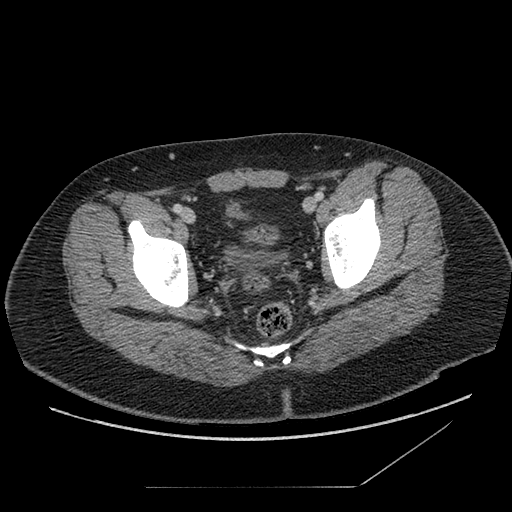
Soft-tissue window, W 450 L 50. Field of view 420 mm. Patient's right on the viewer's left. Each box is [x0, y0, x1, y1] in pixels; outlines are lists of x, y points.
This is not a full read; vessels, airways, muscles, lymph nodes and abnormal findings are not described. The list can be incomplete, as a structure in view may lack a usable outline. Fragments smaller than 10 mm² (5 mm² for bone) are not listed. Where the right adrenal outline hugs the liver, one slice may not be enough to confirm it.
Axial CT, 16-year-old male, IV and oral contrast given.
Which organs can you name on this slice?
Large intestine and rectum.
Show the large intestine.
Outline 260,223 274,224 277,227 279,233 273,245 263,250 255,249 246,238 247,232 253,226.
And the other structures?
Rectum: outline 253,271 264,274 268,277 270,281 269,287 264,292 254,297 248,294 245,288 245,277 249,272; outline 274,301 282,301 287,305 291,316 291,323 289,327 280,336 266,337 258,329 257,314 261,307
Bones: outline 135,220 150,236 166,238 183,247 187,262 187,299 181,305 172,306 158,301 150,295 137,278 132,260 134,249 128,230 130,224; outline 283,344 286,344 287,347 273,356 268,356 254,351 255,348 266,348 271,346 279,346; [284, 357, 289, 363]; outline 367,199 373,202 375,223 379,231 379,248 366,275 349,287 340,287 332,275 324,233 328,225 336,218 355,212
Skin surface: outline 280,132 346,136 388,146 441,171 484,208 511,254 509,295 497,338 489,351 447,370 420,389 362,411 327,419 298,419 244,427 186,425 132,415 76,395 26,366 6,310 6,285 31,229 74,178 99,162 141,148